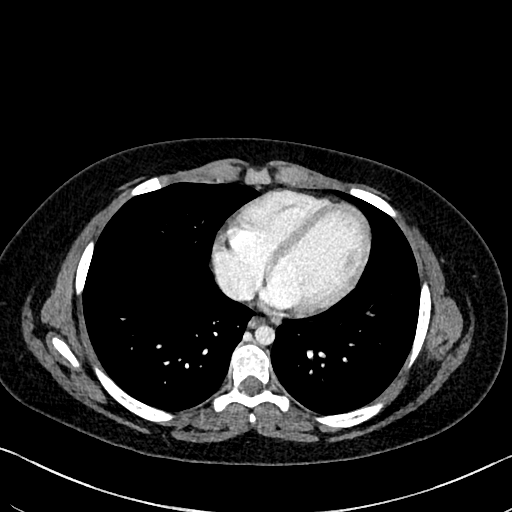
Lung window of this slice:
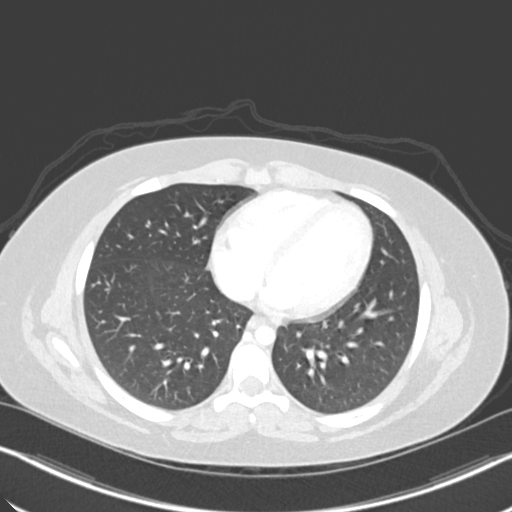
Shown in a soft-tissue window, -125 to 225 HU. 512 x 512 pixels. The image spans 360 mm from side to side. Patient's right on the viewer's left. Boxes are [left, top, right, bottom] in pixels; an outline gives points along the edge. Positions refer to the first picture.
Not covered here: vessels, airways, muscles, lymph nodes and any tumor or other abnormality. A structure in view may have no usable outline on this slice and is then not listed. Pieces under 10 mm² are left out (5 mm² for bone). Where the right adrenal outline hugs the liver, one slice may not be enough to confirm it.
CT, axial slice, 9-year-old female, with contrast.
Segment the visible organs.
The right lung is at outline 181,182 238,184 256,192 217,228 205,266 217,288 230,300 248,308 252,315 215,390 190,407 164,409 131,395 102,364 86,326 84,287 96,243 112,217 134,197. Heart: outline 281,188 345,201 366,218 370,229 367,260 355,285 323,311 304,317 261,313 228,296 219,286 211,266 214,243 223,224 246,204. Vertebral canal: [242, 376, 260, 395]. Esophagus: [248, 316, 266, 328]. Left lung at outline 342,194 374,206 397,225 415,261 419,304 411,346 399,370 384,389 354,409 321,413 301,403 282,384 272,364 272,347 278,327 291,320 319,320 325,312 342,305 341,302 356,288 364,273 372,249 372,226 366,214 with a hole 373,301 372,310 377,315 369,318 363,313 with a hole 311,347 314,349 313,366 304,351 with a hole 318,349 327,356 324,368 319,366 322,360 315,353. Bone at outline 54,338 57,338 62,341 67,346 78,363 76,366 74,366 55,347 52,341; outline 89,244 92,244 91,258 87,268 83,286 78,292 76,289 76,272 82,254; outline 96,369 130,397 151,408 161,411 171,417 164,421 153,421 134,413 121,404 108,392 98,377; outline 154,178 156,178 159,182 159,188 137,194 132,193 132,191 137,186; outline 247,345 256,346 267,357 268,379 264,383 254,375 249,374 238,384 236,389 241,394 249,397 261,394 264,391 268,391 275,396 285,397 288,403 287,409 283,410 270,401 263,401 254,406 247,406 236,401 231,401 221,410 217,411 215,409 214,401 217,398 228,394 235,387 233,379 234,369 231,364 233,355 236,349; outline 379,404 379,409 373,415 363,421 347,427 330,426 318,420 319,418 346,414; outline 352,189 362,190 382,199 393,210 394,215 391,215 368,201 354,195 351,193; outline 425,285 429,292 430,298 429,320 421,347 415,358 410,363 418,324 420,298 422,289. Body surface (skin) at outline 186,138 265,138 336,150 401,170 452,204 489,248 510,306 510,331 503,360 482,400 447,429 375,455 304,465 226,465 154,457 106,443 30,409 3,388 0,384 1,250 30,215 81,170 123,150.